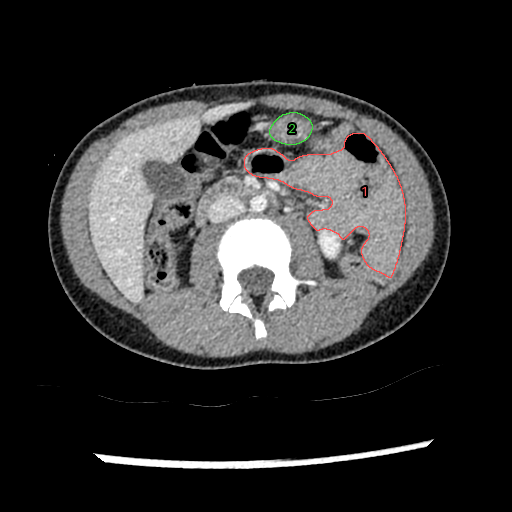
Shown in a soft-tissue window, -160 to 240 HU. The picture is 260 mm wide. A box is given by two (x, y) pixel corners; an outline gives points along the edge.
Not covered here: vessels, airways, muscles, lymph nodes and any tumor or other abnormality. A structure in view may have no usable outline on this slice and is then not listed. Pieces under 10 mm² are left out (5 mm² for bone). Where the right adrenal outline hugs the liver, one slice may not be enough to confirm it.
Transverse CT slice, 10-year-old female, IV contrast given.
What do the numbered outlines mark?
1: small intestine
2: stomach
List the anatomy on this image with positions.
Liver: outline (243, 102) (254, 103) (216, 121) (202, 123) (195, 138) (175, 160) (148, 158) (141, 163) (139, 174) (146, 191) (153, 197) (153, 203) (142, 240) (143, 299) (140, 302) (129, 300) (108, 275) (90, 232) (89, 196) (100, 164) (120, 140) (134, 132) (166, 120) (191, 117) (215, 107). Gallbladder: outline (148, 160) (159, 160) (175, 165) (180, 170) (185, 179) (186, 186) (184, 189) (179, 193) (166, 198) (158, 197) (152, 194) (147, 188) (141, 173) (142, 165). Large intestine at outline (246, 110) (250, 115) (246, 139) (232, 147) (219, 165) (201, 192) (188, 222) (169, 232) (175, 246) (179, 284) (168, 291) (150, 291) (145, 283) (144, 256) (154, 207) (158, 201) (181, 195) (188, 186) (186, 175) (177, 163) (203, 130); outline (341, 123) (350, 123) (355, 126) (356, 130) (351, 131) (345, 136) (342, 141) (342, 145) (339, 148) (323, 153) (315, 151) (310, 147) (309, 142) (312, 137) (315, 135) (328, 132); outline (345, 252) (357, 254) (364, 265) (369, 270) (385, 277) (387, 279) (386, 283) (383, 285) (379, 285) (346, 276) (341, 271) (339, 264) (340, 259). The duodenum is at outline (228, 177) (239, 178) (241, 180) (241, 184) (247, 189) (269, 190) (274, 192) (279, 197) (279, 208) (278, 209) (271, 206) (268, 197) (263, 193) (254, 195) (245, 200) (242, 200) (234, 193) (225, 193) (219, 196) (209, 206) (207, 210) (207, 222) (203, 225) (197, 226) (195, 217) (203, 195) (211, 186). Small intestine: outline (352, 133) (364, 133) (378, 147) (397, 176) (403, 193) (404, 231) (391, 277) (372, 269) (364, 261) (361, 248) (369, 235) (364, 227) (356, 227) (342, 239) (329, 229) (316, 230) (310, 224) (307, 216) (314, 210) (327, 209) (332, 203) (329, 197) (313, 195) (277, 179) (252, 175) (244, 167) (245, 156) (261, 148) (272, 148) (289, 160) (307, 154) (330, 154) (340, 150) (346, 137). The stomach is at outline (289, 112) (297, 112) (304, 115) (310, 120) (312, 124) (312, 129) (309, 136) (305, 140) (296, 144) (281, 143) (274, 140) (269, 134) (269, 129) (273, 122) (282, 114). The left kidney is at outline (322, 231) (334, 234) (341, 244) (341, 251) (337, 258) (334, 260) (326, 258) (318, 246) (317, 236). Bones: outline (252, 218) (270, 220) (283, 231) (291, 249) (288, 263) (290, 275) (294, 279) (309, 279) (314, 283) (300, 283) (295, 287) (295, 297) (290, 306) (270, 310) (270, 302) (279, 294) (271, 288) (274, 273) (255, 263) (242, 269) (236, 277) (241, 287) (238, 295) (251, 314) (251, 317) (248, 317) (237, 312) (231, 313) (221, 307) (224, 274) (217, 255) (226, 231) (236, 222); (254, 319)-(266, 338). Skin surface: outline (251, 80) (307, 84) (353, 96) (387, 113) (414, 137) (433, 163) (448, 204) (449, 246) (441, 275) (428, 299) (405, 324) (382, 339) (335, 359) (199, 369) (172, 365) (130, 351) (105, 337) (81, 315) (64, 291) (54, 268) (48, 238) (48, 215) (60, 171) (87, 133) (140, 100) (188, 86).